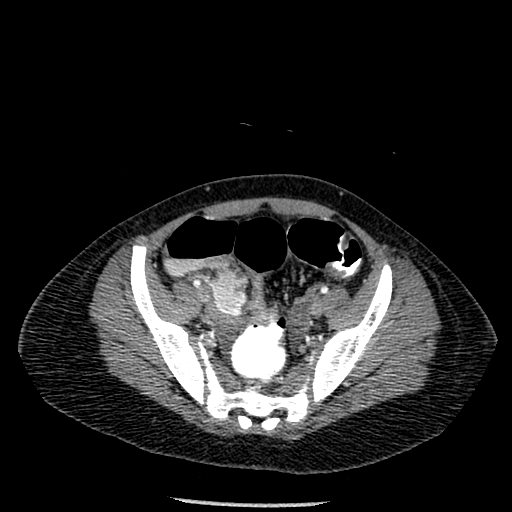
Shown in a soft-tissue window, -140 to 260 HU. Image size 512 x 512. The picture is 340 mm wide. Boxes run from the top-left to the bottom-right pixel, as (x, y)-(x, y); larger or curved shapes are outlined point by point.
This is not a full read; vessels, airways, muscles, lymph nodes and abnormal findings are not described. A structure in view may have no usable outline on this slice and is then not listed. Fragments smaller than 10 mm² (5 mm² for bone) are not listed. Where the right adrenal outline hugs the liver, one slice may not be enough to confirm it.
CT, axial slice, 10-year-old female, IV contrast given.
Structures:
[{"structure": "large intestine", "location": ["outline (198, 214) (217, 219) (272, 216) (286, 225) (299, 217) (327, 218) (345, 227) (361, 246) (360, 267) (347, 279) (334, 279) (289, 255) (279, 270) (264, 279) (266, 301) (282, 311) (286, 321) (286, 362) (281, 372) (266, 383) (242, 378) (230, 362) (232, 345) (252, 313) (251, 281) (245, 270) (238, 264) (229, 264) (172, 277) (164, 268) (161, 253) (164, 240) (181, 222)"]},
{"structure": "small intestine", "location": ["outline (227, 267) (235, 267) (239, 269) (247, 279) (248, 283) (246, 296) (248, 308) (242, 322) (239, 322) (222, 311) (215, 304) (210, 288) (209, 281) (212, 275) (218, 270)"]},
{"structure": "gonads (ovaries)", "location": ["outline (210, 308) (217, 310) (231, 318) (237, 325) (237, 330) (234, 338) (226, 345) (223, 345) (218, 339) (214, 325) (210, 318)", "outline (299, 297) (305, 304) (308, 313) (308, 327) (302, 342) (296, 348) (294, 348) (292, 347) (289, 338) (288, 321) (292, 306) (296, 299)"]},
{"structure": "bones", "location": ["outline (134, 246) (144, 246) (146, 250) (144, 273) (157, 316) (187, 333) (187, 341) (203, 372) (204, 384) (208, 383) (208, 379) (199, 342) (220, 387) (226, 393) (252, 392) (267, 397) (278, 394) (289, 398) (306, 388) (304, 393) (308, 403) (305, 415) (298, 421) (289, 421) (289, 411) (285, 407) (274, 408) (266, 415) (254, 415) (243, 407) (234, 406) (227, 411) (225, 418) (218, 418) (208, 411) (206, 402) (210, 390) (206, 385) (203, 387) (203, 403) (194, 398) (168, 367) (136, 305) (130, 279)", "(238, 416)-(251, 428)", "(262, 418)-(279, 430)", "outline (385, 265) (391, 270) (392, 287) (390, 300) (381, 321) (349, 373) (328, 395) (315, 401) (312, 384) (316, 364) (325, 344) (339, 331) (353, 328) (361, 322) (372, 301)"]},
{"structure": "skin surface", "location": ["outline (256, 174) (310, 176) (357, 195) (425, 245) (478, 302) (494, 331) (493, 349) (467, 399) (435, 436) (373, 465) (338, 473) (298, 476) (259, 469) (217, 467) (149, 453) (87, 427) (54, 408) (42, 396) (22, 359) (18, 340) (28, 310) (47, 283) (96, 238) (149, 206) (200, 184)"]}]